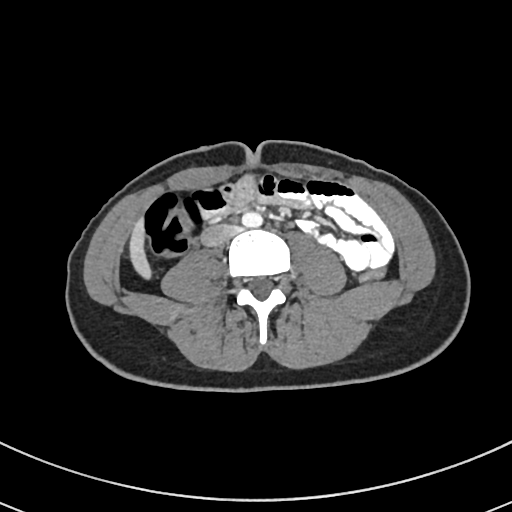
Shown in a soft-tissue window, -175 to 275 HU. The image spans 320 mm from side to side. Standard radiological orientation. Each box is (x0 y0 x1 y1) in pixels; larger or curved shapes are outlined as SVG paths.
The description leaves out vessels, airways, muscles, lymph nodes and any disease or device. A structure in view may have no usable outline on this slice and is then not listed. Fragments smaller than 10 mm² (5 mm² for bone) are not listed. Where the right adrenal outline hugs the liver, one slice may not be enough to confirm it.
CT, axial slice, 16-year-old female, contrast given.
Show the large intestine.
Outline M169 191L174 192L181 198L191 197L202 220L193 231L190 248L182 256L175 258L159 257L150 251L144 223V213L148 206L161 194Z; outline M383 266L387 267L385 275L382 279L367 283L359 282L358 277L361 273Z; about 12.8 cm² on this slice.
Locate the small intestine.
Outline M252 171L270 173L277 178L334 180L350 186L390 231L395 246L393 256L379 267L361 272L350 269L339 252L319 243L296 224V219L310 220L318 222L336 238L349 240L357 237L343 231L318 209L300 210L288 205L253 203L226 215L207 220L202 218L191 194L193 190L230 182Z; about 33.9 cm² on this slice.
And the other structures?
Liver: outline M141 217H143L144 227L143 250L151 270V277L149 280L144 279L135 270L132 265L129 253L130 237L135 224Z; about 3.3 cm² on this slice
Skeleton: outline M254 230L275 234L283 240L289 250V269L266 275L232 276L230 274L229 247L232 240L242 232Z; outline M242 289L248 290L257 300L261 302L264 301L274 289H279L285 296V300L282 303L276 304L267 315L266 341L263 344L259 340L260 330L257 312L251 305H240L237 302V296Z
Outer skin contour: outline M271 140L315 144L366 162L416 189L439 211L457 238L469 270V306L456 336L434 358L404 373L374 381L311 389L191 391L133 381L105 367L77 337L65 302L67 262L88 223L121 188L170 156L220 142L255 146Z